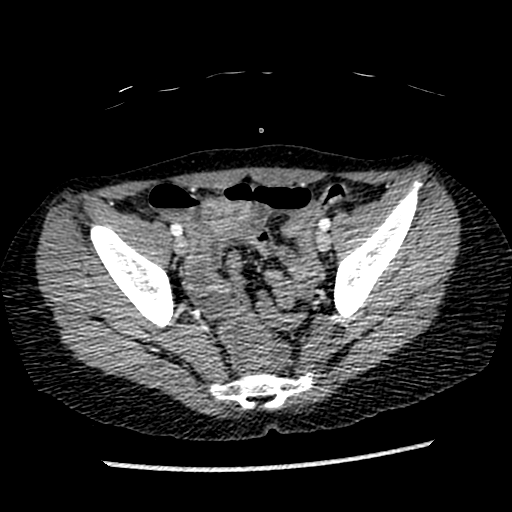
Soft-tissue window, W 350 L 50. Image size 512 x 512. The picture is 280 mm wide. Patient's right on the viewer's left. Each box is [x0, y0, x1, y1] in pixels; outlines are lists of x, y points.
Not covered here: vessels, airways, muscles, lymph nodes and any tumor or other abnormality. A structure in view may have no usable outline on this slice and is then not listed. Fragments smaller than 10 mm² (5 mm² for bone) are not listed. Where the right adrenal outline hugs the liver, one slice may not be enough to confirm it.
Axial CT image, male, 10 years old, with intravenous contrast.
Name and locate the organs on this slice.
- Small intestine: outline 241,181 267,186 304,184 313,191 315,201 309,214 297,235 288,243 297,256 310,289 318,298 312,305 297,310 279,307 265,280 265,272 268,269 285,271 284,265 277,259 265,261 253,247 236,243 223,251 221,262 235,315 222,322 210,321 182,288 180,272 189,248 188,236 179,223 165,221 149,208 147,193 162,182 220,189
- Rectum: outline 226,322 256,325 284,338 290,349 290,359 287,367 269,372 233,373 218,335 219,328
- Large intestine: outline 233,248 236,249 240,255 245,289 253,310 255,312 255,319 250,321 241,320 237,316 236,304 226,267 227,252; outline 260,289 265,289 269,293 273,303 279,310 286,313 292,313 302,310 305,311 307,317 301,324 292,330 278,331 269,328 261,321 256,310 255,294; outline 333,180 339,180 346,185 349,191 349,197 328,208 319,218 316,225 313,237 314,245 326,277 320,287 313,289 301,265 297,250 297,240 311,216 319,196
- Bones: outline 95,226 110,228 129,247 165,272 173,303 172,315 166,325 159,326 144,316 114,281 91,239 91,231; outline 259,375 268,375 294,381 297,381 305,375 309,375 312,379 309,388 296,394 288,395 283,402 276,407 268,407 266,405 276,397 277,395 275,393 248,395 245,399 254,404 245,408 235,399 218,398 211,391 213,386 231,384 250,376; outline 411,192 416,196 416,205 400,247 362,305 351,315 343,316 334,300 336,274 341,261 363,244
- Skin surface: outline 265,144 305,146 358,158 423,156 440,165 482,201 509,237 511,246 510,298 495,344 483,368 466,382 429,401 382,413 347,429 306,434 275,433 255,441 229,444 194,444 141,435 88,419 42,391 22,359 10,326 1,298 0,264 20,226 45,197 60,184 74,178 115,174 201,150